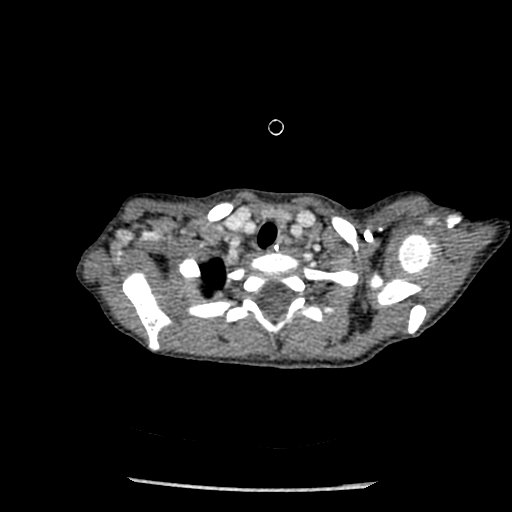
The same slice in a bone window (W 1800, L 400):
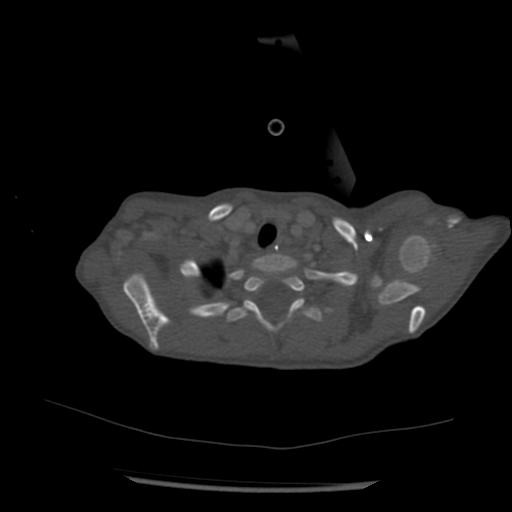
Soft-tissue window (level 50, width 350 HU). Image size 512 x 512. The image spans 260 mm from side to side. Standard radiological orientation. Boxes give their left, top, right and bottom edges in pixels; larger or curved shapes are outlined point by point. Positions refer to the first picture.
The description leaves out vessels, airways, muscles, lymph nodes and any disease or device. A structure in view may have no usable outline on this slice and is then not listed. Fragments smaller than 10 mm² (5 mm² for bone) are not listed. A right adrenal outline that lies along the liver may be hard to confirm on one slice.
Transverse CT slice, 3-year-old boy, IV and oral contrast given.
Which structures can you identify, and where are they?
| Organ or tissue | Where |
|---|---|
| Vertebral canal | left=257, top=280, right=290, bottom=318 |
| Right lung | left=200, top=258, right=225, bottom=295 |
| Esophagus | left=272, top=239, right=289, bottom=252 |
| Bone | outline (136, 273) (142, 275) (148, 285) (156, 307) (169, 319) (169, 321) (164, 324) (156, 334) (158, 347) (155, 349) (150, 346) (147, 330) (142, 323) (132, 301) (123, 290) (123, 283) (131, 275); left=179, top=260, right=198, bottom=277; left=191, top=302, right=229, bottom=317; left=208, top=203, right=232, bottom=220; outline (245, 299) (251, 300) (258, 307) (262, 317) (274, 328) (273, 329) (269, 329) (257, 318) (256, 314) (249, 309) (245, 310) (246, 314) (241, 318) (229, 321) (227, 319) (227, 313) (233, 308) (242, 308) (244, 306) (243, 302); left=229, top=269, right=244, bottom=279; left=244, top=276, right=263, bottom=291; left=252, top=254, right=296, bottom=272; left=283, top=276, right=304, bottom=291; left=289, top=298, right=304, bottom=315; outline (305, 269) (318, 270) (326, 273) (347, 271) (355, 274) (357, 276) (357, 280) (353, 285) (347, 286) (330, 278) (311, 279) (305, 275); left=304, top=307, right=321, bottom=321; left=333, top=218, right=355, bottom=242; left=372, top=276, right=381, bottom=287; left=378, top=280, right=419, bottom=304; left=399, top=235, right=430, bottom=272; left=408, top=305, right=425, bottom=332 |
| Body surface (skin) | outline (233, 188) (308, 192) (349, 206) (364, 206) (399, 192) (417, 192) (468, 216) (504, 220) (510, 224) (511, 231) (510, 237) (441, 318) (418, 335) (391, 345) (357, 365) (287, 369) (189, 360) (154, 353) (121, 332) (107, 318) (80, 280) (80, 260) (122, 204) (134, 195) (146, 192) (205, 195) |